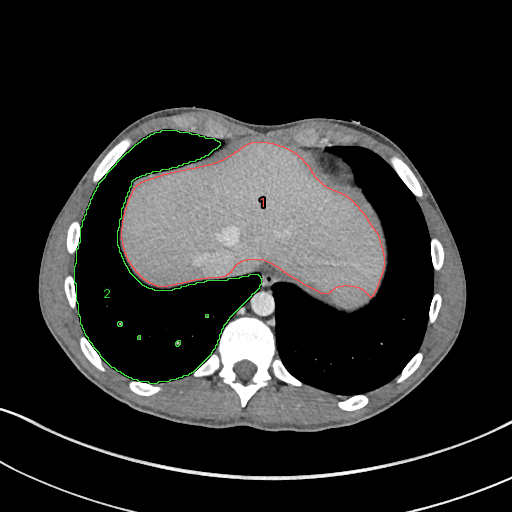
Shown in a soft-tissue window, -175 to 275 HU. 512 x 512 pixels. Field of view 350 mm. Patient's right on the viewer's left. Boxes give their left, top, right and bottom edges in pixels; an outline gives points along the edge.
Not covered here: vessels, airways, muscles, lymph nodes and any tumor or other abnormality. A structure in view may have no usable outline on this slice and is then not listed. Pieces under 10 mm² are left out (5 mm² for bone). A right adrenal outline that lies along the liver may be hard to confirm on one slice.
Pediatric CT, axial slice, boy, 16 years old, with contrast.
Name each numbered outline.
1: liver
2: right lung
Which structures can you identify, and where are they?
[{"structure": "right lung", "location": ["outline (161, 130) (214, 138) (220, 145) (200, 159) (147, 173) (131, 182) (117, 231) (119, 251) (129, 271) (143, 285) (155, 290) (171, 290) (196, 282) (249, 274) (258, 274) (261, 284) (229, 318) (215, 348) (193, 372) (169, 381) (149, 383) (132, 379) (111, 367) (88, 340) (78, 314) (74, 266) (82, 220) (98, 183) (135, 144)"]},
{"structure": "liver", "location": ["outline (251, 142) (273, 143) (293, 151) (324, 185) (346, 195) (364, 213) (379, 236) (384, 255) (383, 272) (371, 297) (362, 289) (348, 285) (321, 293) (262, 259) (243, 260) (225, 276) (167, 286) (154, 285) (135, 271) (126, 257) (121, 239) (123, 215) (134, 187) (156, 176) (212, 164)"]},
{"structure": "spinal canal", "location": ["left=234, top=359, right=255, bottom=379"]},
{"structure": "esophagus", "location": ["left=262, top=268, right=280, bottom=285"]},
{"structure": "left lung", "location": ["outline (334, 146) (366, 148) (395, 172) (421, 210) (429, 234) (433, 267) (433, 292) (419, 348) (392, 379) (369, 391) (350, 395) (309, 385) (286, 368) (276, 344) (276, 301) (272, 291) (278, 282) (293, 284) (338, 312) (351, 314) (368, 305) (382, 285) (388, 268) (388, 245) (382, 222) (356, 183) (351, 167) (330, 151)"]},
{"structure": "heart", "location": ["outline (315, 152) (326, 152) (341, 159) (350, 168) (354, 180) (353, 182) (344, 183) (328, 175) (322, 169) (314, 157)"]},
{"structure": "spleen", "location": ["left=331, top=287, right=368, bottom=308"]},
{"structure": "skeleton", "location": ["left=64, top=277, right=75, bottom=307", "left=66, top=222, right=79, bottom=252", "outline (82, 338) (84, 338) (89, 343) (98, 355) (103, 370) (96, 367) (85, 356) (80, 346) (80, 340)", "outline (124, 140) (127, 140) (129, 142) (128, 146) (103, 175) (97, 180) (94, 180) (94, 174) (102, 160) (110, 151)", "left=130, top=382, right=159, bottom=396", "outline (214, 355) (217, 356) (219, 360) (218, 367) (211, 373) (196, 376) (194, 374) (195, 372)", "outline (240, 318) (255, 318) (263, 323) (272, 335) (274, 347) (267, 368) (270, 378) (265, 385) (256, 390) (244, 406) (242, 406) (237, 392) (219, 374) (223, 368) (219, 349) (222, 335) (230, 323) with a hole (244, 358) (251, 360) (257, 366) (253, 378) (255, 382) (247, 386) (232, 382) (235, 378) (232, 366) (236, 361)", "outline (275, 360) (278, 360) (286, 371) (300, 383) (300, 385) (294, 385) (280, 379) (275, 374) (274, 367) (272, 365)", "left=338, top=395, right=367, bottom=410", "outline (394, 158) (397, 158) (404, 163) (414, 175) (421, 188) (421, 195) (416, 195) (398, 174) (392, 162)", "outline (417, 354) (421, 354) (422, 356) (419, 365) (405, 379) (398, 381) (402, 375) (404, 368)", "left=430, top=294, right=441, bottom=321", "left=431, top=240, right=444, bottom=269"]},
{"structure": "outer skin contour", "location": ["outline (170, 108) (203, 108) (242, 122) (264, 125) (310, 118) (350, 120) (381, 134) (407, 157) (447, 224) (465, 279) (465, 309) (457, 337) (444, 357) (417, 386) (388, 408) (352, 425) (321, 431) (269, 431) (247, 425) (185, 425) (156, 417) (109, 395) (77, 368) (53, 336) (40, 307) (38, 282) (48, 235) (72, 192) (107, 146) (137, 120)"]}]